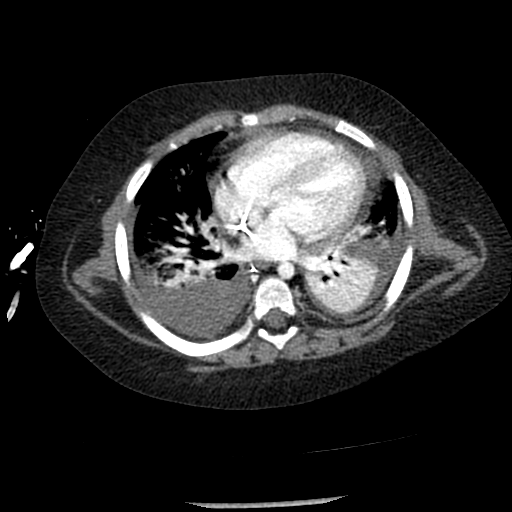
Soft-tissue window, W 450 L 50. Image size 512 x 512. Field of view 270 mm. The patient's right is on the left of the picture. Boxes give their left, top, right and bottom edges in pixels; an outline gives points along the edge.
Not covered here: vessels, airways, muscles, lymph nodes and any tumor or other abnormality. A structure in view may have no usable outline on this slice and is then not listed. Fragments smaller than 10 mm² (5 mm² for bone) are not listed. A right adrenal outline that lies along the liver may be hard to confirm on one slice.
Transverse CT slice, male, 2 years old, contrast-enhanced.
On this slice:
- Right lung: outline (210, 130) (225, 130) (233, 143) (224, 171) (212, 184) (213, 212) (202, 229) (205, 246) (213, 257) (196, 259) (186, 249) (173, 247) (157, 263) (145, 263) (136, 257) (131, 246) (134, 198) (164, 154) (193, 136)
- Heart: outline (284, 126) (324, 131) (345, 144) (361, 163) (365, 187) (359, 210) (341, 236) (295, 258) (277, 260) (244, 249) (228, 237) (208, 185) (217, 170) (235, 152) (256, 138)
- Esophagus: left=245, top=262, right=268, bottom=272
- Spinal canal: left=266, top=309, right=287, bottom=330
- Left lung: left=371, top=182, right=397, bottom=230
- Bones: left=115, top=223, right=129, bottom=280; outline (147, 163) (150, 164) (147, 175) (133, 197) (130, 200) (128, 200) (126, 192) (130, 180) (135, 173); outline (142, 314) (152, 318) (175, 336) (189, 342) (200, 344) (220, 340) (236, 333) (245, 324) (249, 317) (251, 318) (254, 325) (246, 337) (231, 346) (215, 353) (195, 356) (183, 353) (160, 339) (148, 327) (143, 319); left=243, top=115, right=257, bottom=125; left=255, top=278, right=294, bottom=318; left=258, top=327, right=296, bottom=348; outline (340, 121) (343, 121) (362, 132) (371, 140) (373, 146) (371, 147) (365, 145) (351, 136) (341, 131) (337, 131) (336, 127); outline (409, 247) (411, 247) (411, 263) (406, 280) (398, 296) (388, 306) (388, 290) (398, 266); outline (395, 174) (403, 180) (410, 196) (412, 206) (411, 224) (409, 224) (406, 220) (400, 204) (400, 199) (396, 189) (396, 179) (394, 175)
- Skin surface: outline (313, 72) (351, 76) (387, 92) (412, 112) (469, 170) (510, 228) (510, 293) (441, 343) (355, 387) (305, 403) (253, 410) (216, 409) (157, 399) (116, 382) (57, 331) (45, 314) (36, 292) (36, 265) (44, 239) (42, 226) (62, 183) (101, 128) (124, 106) (148, 92) (190, 82)